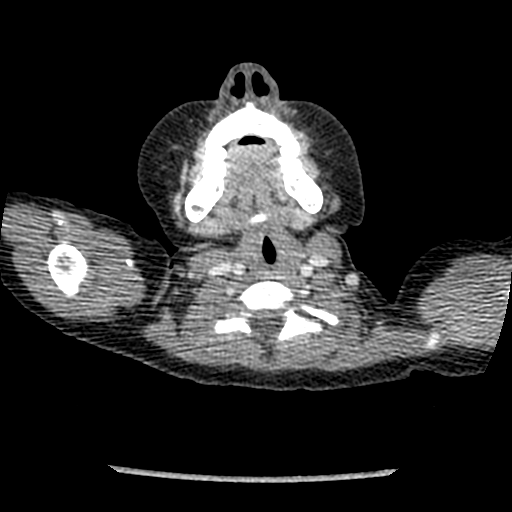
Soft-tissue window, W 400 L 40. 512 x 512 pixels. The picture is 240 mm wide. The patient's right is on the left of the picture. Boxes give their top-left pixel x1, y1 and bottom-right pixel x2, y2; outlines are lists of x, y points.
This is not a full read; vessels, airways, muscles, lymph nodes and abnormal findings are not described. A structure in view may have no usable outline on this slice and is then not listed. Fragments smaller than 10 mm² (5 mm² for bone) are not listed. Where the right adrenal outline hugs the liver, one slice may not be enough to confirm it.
CT, axial slice, female, 3 years old, IV and oral contrast given.
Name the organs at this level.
Esophagus and spinal canal.
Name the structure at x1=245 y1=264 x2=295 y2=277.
Esophagus.
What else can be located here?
Spinal canal: x1=247 y1=308 x2=284 y2=336
Skeleton: x1=47 y1=242 x2=86 y2=296; outline [248, 102, 290, 129, 300, 145, 301, 152, 297, 157, 321, 191, 321, 207, 315, 213, 307, 212, 285, 190, 283, 174, 279, 169, 281, 145, 271, 137, 247, 133, 222, 146, 229, 153, 223, 162, 230, 164, 223, 178, 222, 195, 205, 217, 193, 222, 186, 215, 185, 199, 200, 173, 205, 141, 219, 122, 244, 108]; x1=215 y1=317 x2=250 y2=333; x1=240 y1=281 x2=292 y2=309; x1=250 y1=213 x2=265 y2=223; outline [290, 308, 294, 308, 293, 312, 296, 315, 305, 319, 306, 321, 318, 324, 321, 329, 318, 332, 311, 331, 298, 334, 288, 339, 281, 339, 279, 335, 287, 320, 287, 316, 285, 315, 285, 313]; x1=302 y1=306 x2=337 y2=324
Outer skin contour: outline [243, 69, 256, 70, 290, 98, 325, 109, 348, 133, 359, 161, 364, 192, 363, 211, 349, 235, 348, 246, 358, 267, 382, 290, 395, 289, 423, 254, 442, 243, 458, 239, 510, 239, 510, 304, 493, 349, 478, 371, 466, 376, 416, 373, 379, 384, 319, 391, 208, 385, 170, 375, 76, 339, 32, 313, 1, 285, 1, 209, 16, 194, 58, 198, 121, 220, 142, 232, 151, 232, 155, 227, 154, 216, 137, 176, 138, 158, 147, 136, 170, 111, 213, 95]